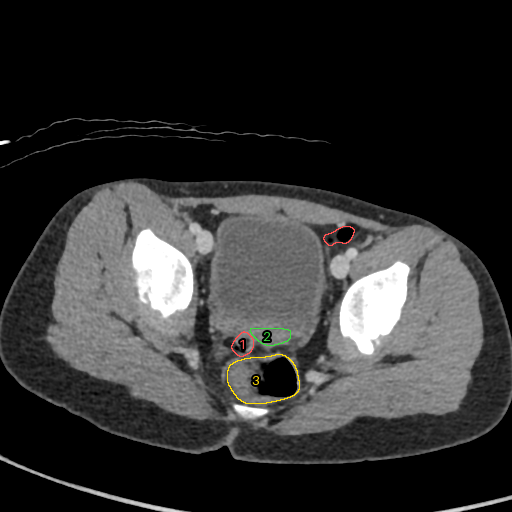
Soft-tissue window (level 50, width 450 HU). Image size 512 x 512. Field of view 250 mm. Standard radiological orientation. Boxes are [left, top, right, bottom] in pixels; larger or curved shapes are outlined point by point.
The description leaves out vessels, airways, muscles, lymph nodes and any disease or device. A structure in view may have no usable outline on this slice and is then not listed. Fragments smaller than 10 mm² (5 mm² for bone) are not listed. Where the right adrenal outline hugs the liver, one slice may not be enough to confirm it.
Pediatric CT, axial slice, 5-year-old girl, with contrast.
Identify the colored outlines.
1: large intestine
2: uterus and cervix
3: rectum
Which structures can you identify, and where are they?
Large intestine: outline 243,331 247,332 252,337 253,347 249,353 243,356 239,356 232,350 231,345 235,338; outline 342,226 350,226 354,229 351,239 346,243 336,242 332,245 328,245 323,239 324,235. Urinary bladder at outline 234,217 291,220 316,235 322,250 322,277 317,311 310,320 292,326 264,327 237,321 219,310 211,283 216,236 220,224. Rectum: outline 275,354 285,355 295,365 299,380 298,391 290,397 266,403 245,403 238,399 227,382 229,365 244,358. The uterus and cervix are at outline 250,328 288,329 290,330 290,338 282,343 266,345 258,341 251,334 249,330. Bones at outline 144,230 151,231 159,239 179,251 191,267 193,282 191,298 184,308 167,316 153,308 147,301 142,300 138,290 138,274 132,263 132,254 136,239; [237, 406, 263, 415]; outline 397,262 403,263 408,268 405,300 399,317 391,330 381,335 373,344 373,350 370,353 363,353 355,342 341,331 342,301 355,282. The skin surface is at outline 130,178 248,180 307,186 411,214 441,228 466,245 482,262 510,316 510,412 483,435 448,449 379,461 289,465 249,462 217,451 185,453 147,445 106,432 35,396 1,368 1,298 45,227 67,201 93,186.